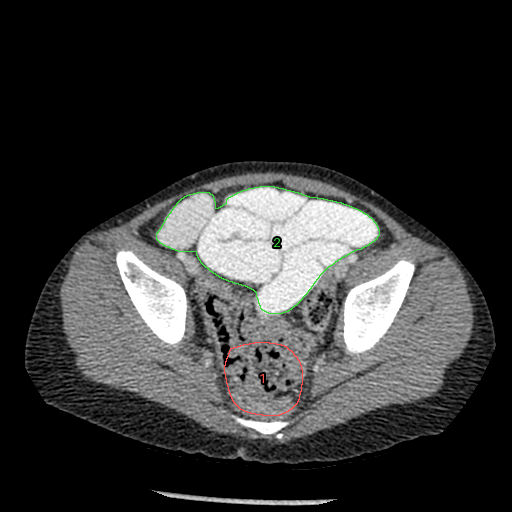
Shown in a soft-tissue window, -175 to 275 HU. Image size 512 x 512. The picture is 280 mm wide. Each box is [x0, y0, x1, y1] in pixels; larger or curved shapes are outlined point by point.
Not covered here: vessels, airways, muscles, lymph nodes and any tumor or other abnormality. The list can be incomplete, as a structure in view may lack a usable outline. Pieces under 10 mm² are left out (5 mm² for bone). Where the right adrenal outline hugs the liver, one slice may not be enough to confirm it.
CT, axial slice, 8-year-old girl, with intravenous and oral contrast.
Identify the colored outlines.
1: rectum
2: small bowel
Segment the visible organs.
Small bowel: outline 259,186 274,186 349,205 371,217 379,235 368,245 329,266 302,299 282,313 262,310 252,289 210,271 200,262 195,251 178,251 156,239 164,220 184,196 209,192 217,208 237,192
Large bowel: outline 200,276 215,278 235,289 247,298 259,314 265,316 288,314 322,280 332,280 336,290 335,304 318,348 305,357 283,341 262,338 237,341 221,353 210,341 198,302 196,281
Rectum: outline 254,342 284,345 300,362 302,384 299,399 291,409 279,415 244,411 230,396 224,373 229,350
Bone: outline 121,251 130,251 150,269 175,282 183,289 186,298 185,329 181,339 177,342 171,344 158,337 136,309 117,265 116,258; outline 238,418 247,421 250,420 266,423 278,421 285,422 286,424 272,433 265,434 253,427 242,424 237,420; outline 400,260 411,263 413,271 392,322 371,347 358,352 350,351 343,336 343,311 349,292 356,286 384,274
Body surface (skin): outline 240,161 307,163 349,176 434,233 471,274 490,313 493,347 471,393 441,430 340,461 295,465 258,463 215,459 147,445 70,415 43,397 28,371 26,338 40,293 68,250 98,224 181,178 206,168